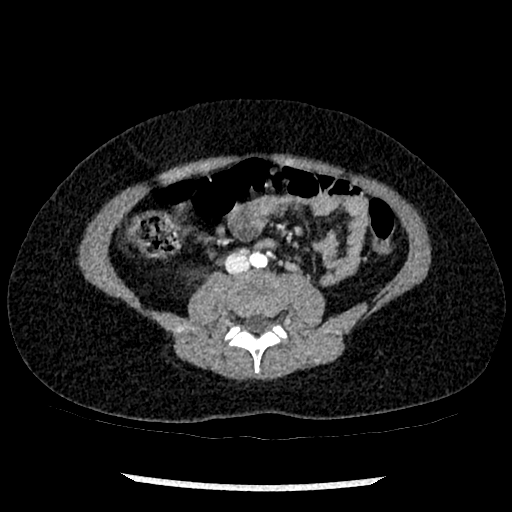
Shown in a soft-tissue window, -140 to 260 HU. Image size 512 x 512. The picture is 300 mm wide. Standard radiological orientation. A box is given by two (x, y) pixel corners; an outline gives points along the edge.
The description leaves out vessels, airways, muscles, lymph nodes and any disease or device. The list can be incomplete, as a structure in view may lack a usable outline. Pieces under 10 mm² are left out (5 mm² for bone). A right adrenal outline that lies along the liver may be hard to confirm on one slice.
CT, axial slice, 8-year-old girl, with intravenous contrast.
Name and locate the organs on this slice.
| Structure | Location |
|---|---|
| Large intestine | outline (185, 178) (195, 178) (197, 187) (188, 198) (185, 207) (181, 252) (168, 259) (149, 259) (128, 241) (125, 232) (126, 224) (131, 215) (139, 210) (158, 189); (368, 196)-(398, 254) |
| Small intestine | outline (247, 156) (261, 156) (277, 164) (339, 176) (364, 189) (367, 232) (359, 269) (354, 277) (333, 285) (318, 286) (317, 279) (323, 265) (320, 255) (310, 245) (336, 224) (347, 227) (348, 214) (343, 206) (324, 217) (297, 206) (278, 211) (268, 220) (263, 231) (280, 241) (277, 250) (258, 250) (251, 243) (236, 241) (223, 218) (203, 220) (193, 214) (189, 199) (198, 188) (198, 178); (283, 260)-(300, 271) |
| Bones | outline (275, 326) (279, 326) (285, 332) (286, 336) (284, 338) (281, 337) (277, 343) (268, 346) (262, 352) (259, 359) (259, 370) (257, 372) (254, 368) (254, 359) (252, 354) (245, 348) (236, 345) (230, 345) (229, 343) (231, 339) (225, 338) (227, 333) (233, 327) (238, 327) (241, 332) (245, 331) (254, 338) (258, 339) (266, 332) (272, 331) (273, 327) |
| Skin surface | outline (228, 97) (288, 98) (351, 114) (405, 146) (456, 193) (487, 240) (499, 269) (505, 296) (495, 343) (484, 368) (471, 383) (436, 401) (361, 417) (304, 419) (264, 413) (168, 424) (121, 419) (86, 409) (55, 393) (30, 370) (12, 332) (7, 292) (14, 262) (39, 210) (81, 161) (121, 132) (165, 112) |